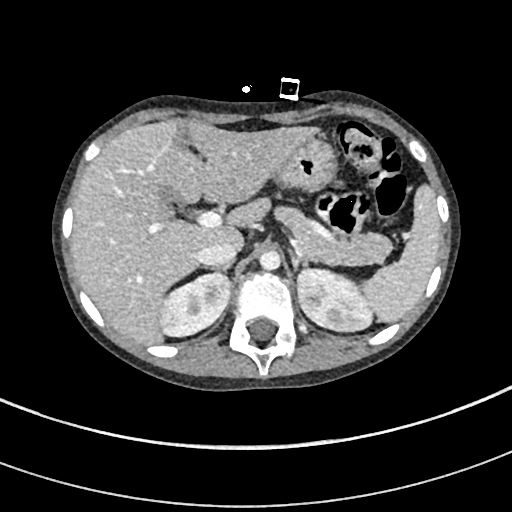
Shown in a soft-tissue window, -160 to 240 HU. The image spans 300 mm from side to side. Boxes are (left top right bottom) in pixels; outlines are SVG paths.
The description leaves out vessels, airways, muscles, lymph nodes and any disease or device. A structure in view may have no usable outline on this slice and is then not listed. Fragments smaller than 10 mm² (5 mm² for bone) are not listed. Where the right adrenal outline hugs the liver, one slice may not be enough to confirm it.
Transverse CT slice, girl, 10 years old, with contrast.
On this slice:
| Label | Position |
|---|---|
| Spinal canal | outline M258 321H266L273 326L274 332L266 340H259L255 338L251 333L250 326Z |
| Liver | outline M181 118L196 119L236 132H261L282 127H314L319 130L249 198L251 201L268 198L270 209L262 218L239 229L243 238L242 248L236 250L228 244L203 248L196 254L198 267L167 288L157 314V326L163 340L157 344H144L114 329L74 275L69 250L74 224L73 197L86 166L113 138L132 128Z with a hole M180 204L196 209L198 215L193 220L180 215L177 211Z; about 104.8 cm² on this slice |
| Gallbladder | (178 205 197 219) |
| Spleen | outline M422 183L431 188L435 199L439 222L436 258L415 305L400 318L383 321L374 315L361 283L380 268L400 259L411 235L414 197Z; about 17.3 cm² on this slice |
| Stomach | outline M313 139L324 140L332 147L336 158V173L334 177L315 191L299 187H278L273 180V176L303 145Z; about 7.9 cm² on this slice |
| Pancreas | outline M277 206H288L300 211L309 220L316 233L331 241L350 242L361 234L378 233L389 239L392 248L383 261L368 265H337L305 260L300 255L294 234L274 216V209Z; about 11.2 cm² on this slice |
| Small intestine | outline M356 190H363L368 195L371 200L370 212L363 220L362 228L358 233L353 235L338 233L315 212L314 205L316 198L322 192L330 191L339 196L346 192Z; about 6.8 cm² on this slice |
| Large intestine | outline M347 119L364 123L380 137L391 136L396 140V150L402 158L401 170L408 177L409 188L407 198L391 225H385L384 220L378 217L372 191L365 175L347 159L338 144L335 135L336 126L340 121Z; about 14.3 cm² on this slice |
| Right adrenal gland | (209 265 230 270) |
| Left adrenal gland | (287 248 297 272) |
| Right kidney | outline M211 273L224 274L229 279V298L224 310L211 324L197 333L177 337L165 335L160 329L159 316L167 295L198 276Z; about 11.3 cm² on this slice |
| Left kidney | outline M305 268L331 270L351 280L369 305L372 322L360 330L335 331L308 317L300 306L297 294L298 274Z; about 12.5 cm² on this slice |
| Skeleton | (62 208 72 237); outline M82 292L89 298L98 311L103 322L102 325L98 324L86 311L80 299V294Z; (86 144 99 159); (148 346 177 357); outline M266 273L271 277H277L289 293L295 338L290 355L286 352L275 356L263 375L251 357L231 347L230 337L234 323L241 314L239 299L244 283L252 280L256 275L262 276Z with a hole M258 315H265L275 320L280 327L275 337L277 344L264 350L247 343L249 335L244 326L246 320Z; outline M395 324L398 326L397 331L389 339L378 344L370 343L369 341L374 336L382 330Z; (410 141 425 161); (426 267 440 295); (437 196 447 221) |
| Outer skin contour | outline M324 90L354 92L398 114L431 145L453 188L459 210L457 257L439 306L419 332L392 355L374 365L328 383L290 389H190L153 377L103 347L74 314L60 280L52 247V216L56 198L70 161L82 143L125 108L153 96L175 94L226 102H282L291 105L308 92Z |